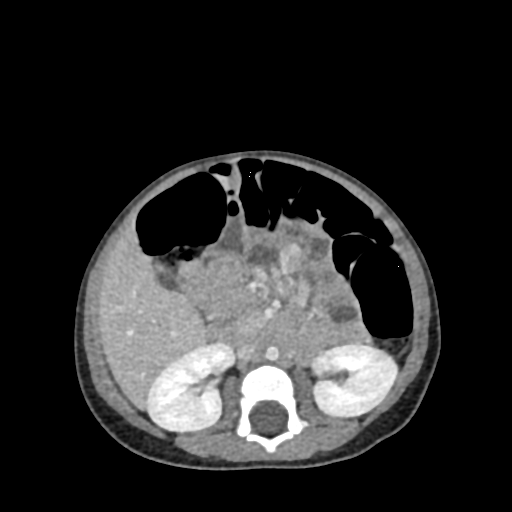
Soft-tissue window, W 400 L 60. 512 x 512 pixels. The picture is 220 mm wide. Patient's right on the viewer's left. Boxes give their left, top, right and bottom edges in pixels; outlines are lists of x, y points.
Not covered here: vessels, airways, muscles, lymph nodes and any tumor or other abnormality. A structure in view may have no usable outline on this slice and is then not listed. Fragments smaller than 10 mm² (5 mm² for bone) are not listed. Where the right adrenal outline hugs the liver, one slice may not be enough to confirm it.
Pediatric CT, axial slice, female, younger than 2 years, contrast given.
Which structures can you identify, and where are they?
Liver: outline (128, 227) (136, 248) (150, 264) (156, 284) (165, 292) (189, 300) (201, 316) (207, 336) (206, 342) (174, 357) (153, 376) (145, 392) (143, 411) (131, 403) (118, 385) (103, 351) (98, 321) (106, 267). Large intestine at outline (197, 170) (211, 173) (223, 185) (227, 218) (216, 242) (200, 256) (188, 261) (176, 275) (165, 268) (154, 267) (139, 249) (133, 221) (148, 200); outline (377, 244) (389, 246) (400, 254) (411, 284) (415, 313) (413, 339) (409, 349) (398, 359) (369, 341) (358, 305) (348, 285) (350, 270) (356, 259) (366, 249). Right kidney at outline (212, 343) (223, 344) (234, 354) (233, 364) (224, 373) (210, 375) (203, 381) (205, 386) (215, 387) (219, 392) (221, 413) (218, 419) (208, 427) (189, 432) (161, 427) (153, 421) (147, 410) (147, 394) (151, 383) (175, 359). The gallbladder is at left=153, top=269, right=179, bottom=292. The small intestine is at outline (241, 157) (274, 158) (317, 170) (354, 192) (389, 226) (397, 239) (397, 247) (384, 243) (369, 245) (356, 257) (347, 277) (366, 343) (348, 342) (321, 348) (302, 332) (269, 325) (286, 306) (307, 307) (314, 298) (315, 287) (304, 251) (294, 241) (278, 251) (277, 264) (261, 263) (250, 269) (248, 285) (255, 304) (240, 311) (233, 319) (221, 321) (216, 327) (217, 340) (209, 339) (206, 320) (197, 305) (181, 291) (179, 277) (188, 264) (200, 259) (219, 242) (228, 223) (226, 187) (218, 176) (203, 167). Duodenum at outline (223, 323) (233, 323) (235, 325) (235, 330) (246, 338) (256, 336) (268, 328) (278, 328) (296, 332) (309, 338) (316, 344) (318, 350) (317, 354) (305, 367) (301, 367) (291, 359) (281, 355) (276, 346) (253, 347) (246, 344) (230, 346) (222, 342) (218, 336) (218, 330). Pancreas at outline (248, 310) (256, 310) (262, 313) (267, 318) (267, 322) (256, 333) (251, 335) (244, 335) (238, 331) (236, 322) (238, 317). Spinal canal: outline (266, 401) (272, 401) (281, 404) (286, 413) (285, 425) (281, 430) (275, 433) (264, 433) (258, 430) (252, 424) (251, 421) (252, 409) (258, 403). Left kidney: outline (347, 344) (364, 344) (387, 353) (398, 370) (389, 391) (374, 408) (361, 415) (340, 418) (326, 415) (318, 408) (313, 386) (321, 380) (330, 380) (342, 385) (348, 376) (347, 371) (344, 368) (330, 375) (317, 377) (311, 369) (311, 363) (327, 350). Bones at outline (262, 366) (276, 367) (287, 375) (291, 382) (296, 415) (300, 421) (306, 423) (298, 433) (281, 441) (273, 451) (268, 451) (257, 441) (249, 441) (245, 436) (241, 436) (237, 432) (242, 415) (241, 400) (244, 396) (241, 390) (242, 383) (251, 371) with a hole (261, 399) (276, 399) (285, 406) (289, 414) (289, 430) (271, 440) (249, 432) (248, 412). Skin surface: outline (250, 151) (298, 154) (332, 166) (363, 184) (401, 223) (425, 261) (435, 292) (441, 334) (435, 369) (411, 418) (380, 443) (348, 459) (299, 469) (233, 471) (190, 469) (153, 461) (119, 443) (98, 422) (80, 388) (74, 361) (74, 316) (82, 277) (104, 233) (154, 181) (195, 160).